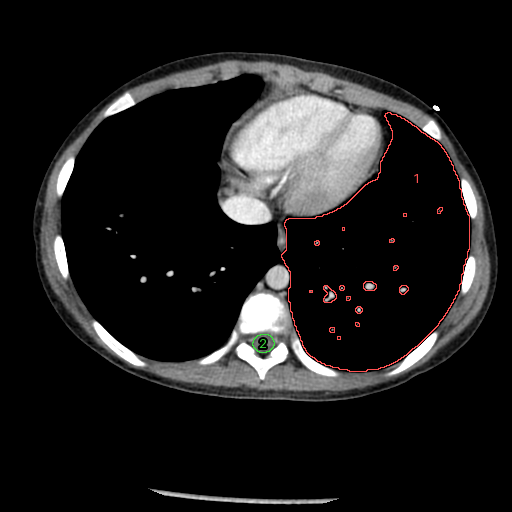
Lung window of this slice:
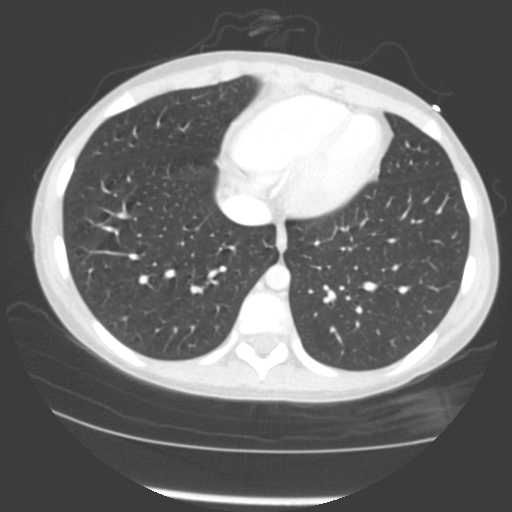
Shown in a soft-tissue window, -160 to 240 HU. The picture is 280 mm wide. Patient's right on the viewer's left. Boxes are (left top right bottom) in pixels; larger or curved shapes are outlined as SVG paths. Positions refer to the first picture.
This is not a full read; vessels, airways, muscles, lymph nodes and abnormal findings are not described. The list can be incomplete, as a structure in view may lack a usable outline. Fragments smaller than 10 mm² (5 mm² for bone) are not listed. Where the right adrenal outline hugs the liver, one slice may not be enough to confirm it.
Pediatric CT, axial slice, female, 8 years old, IV and oral contrast given.
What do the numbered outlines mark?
1: left lung
2: vertebral canal
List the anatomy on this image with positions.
| Label | Position |
|---|---|
| Right lung | outline M244 74L255 77L261 86L255 98L225 132L215 161L219 169L215 200L221 211L238 224H274L279 260L267 269L245 296L229 334L216 348L204 355L177 361L147 357L119 341L91 313L80 296L70 273L62 235L64 191L80 151L107 118L170 90L217 84Z |
| Heart | outline M296 94L321 96L355 111L371 114L381 129L379 151L361 183L335 206L301 216L282 212L269 203L244 176L231 154L236 136L252 118L275 102Z |
| Vertebral canal | (252 334 274 352) |
| Esophagus | (277 221 285 252) |
| Left lung | outline M387 112L404 118L437 141L449 157L469 215V249L459 290L438 325L397 361L378 369L349 371L317 361L302 345L288 301L290 272L281 257L286 249L284 222L288 218H314L331 212L377 178L380 161L392 138L384 116Z with a hole M366 281H371L376 287L366 290L363 287Z with a hole M325 285L336 295L330 302L323 300L327 294L323 288Z |
| Bone | (54 237 67 276); (57 159 73 194); outline M96 323L99 324L116 341L128 349L143 364L136 365L123 358L109 347L98 335L94 326V324Z; (106 94 133 114); outline M234 333L235 338L233 342L217 359L207 363L203 362L207 357L227 346L232 339Z; outline M241 343H244L249 346L253 350L254 355L263 360L269 358L271 356V352L281 343L286 347L287 353L285 358L282 361L271 366L265 372L264 377L261 379L257 370L250 363L238 355L237 347Z; (241 294 282 332); outline M296 340L298 341L301 349L308 357L330 370L332 372V375H324L317 373L305 365L296 353L294 347V343Z; outline M432 334L435 335V339L433 344L426 353L405 369L396 373H392L403 363L409 354Z; (423 121 439 137); (462 180 476 217); (462 257 475 291) |
| Body surface (skin) | outline M217 52L281 54L359 70L403 88L440 116L483 186L497 252L496 282L489 307L475 332L450 357L399 385L350 399H238L181 391L133 375L99 355L66 326L42 286L34 248V209L51 161L81 120L126 82L175 60Z |